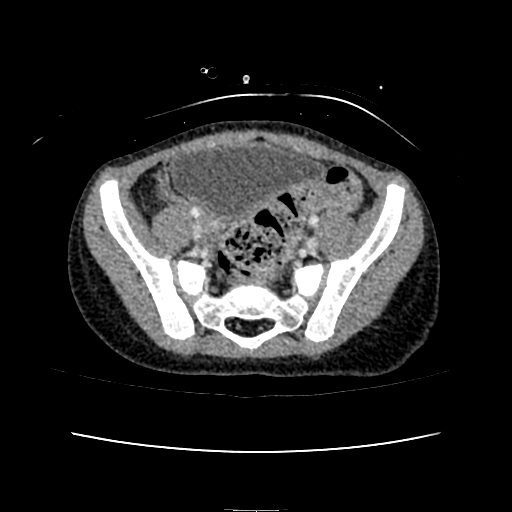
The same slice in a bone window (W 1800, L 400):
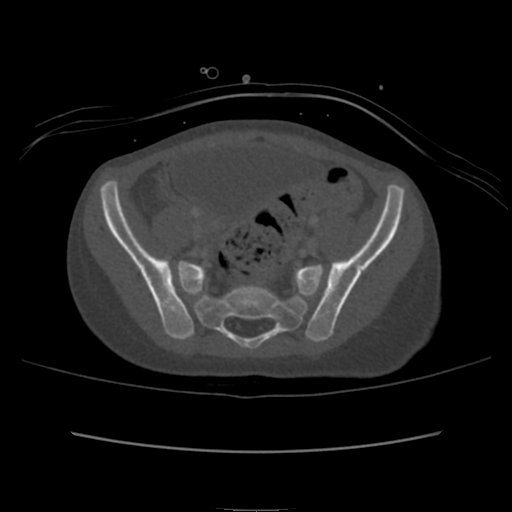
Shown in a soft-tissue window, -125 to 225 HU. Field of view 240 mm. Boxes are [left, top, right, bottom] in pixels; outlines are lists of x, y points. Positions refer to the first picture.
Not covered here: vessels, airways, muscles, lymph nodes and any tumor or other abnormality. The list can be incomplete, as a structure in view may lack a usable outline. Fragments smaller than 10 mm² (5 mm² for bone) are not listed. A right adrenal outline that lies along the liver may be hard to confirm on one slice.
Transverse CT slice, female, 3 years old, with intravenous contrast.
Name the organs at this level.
Urinary bladder, rectum and large intestine.
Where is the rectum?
Outline 241,221 255,224 279,240 286,254 285,262 279,269 260,277 237,277 228,275 220,269 216,261 218,242 230,227.
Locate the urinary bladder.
Outline 247,142 269,144 316,160 323,165 324,175 318,181 278,191 232,218 214,215 174,185 171,163 177,154.
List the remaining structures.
Large intestine: outline 333,165 346,166 359,178 362,187 361,203 356,210 350,212 338,207 309,212 305,217 295,253 288,259 281,240 248,216 261,204 283,191 321,182 326,177 327,169
Bones: outline 109,180 117,183 123,213 136,239 149,254 166,259 169,263 176,293 185,305 193,323 193,333 184,339 172,337 164,330 160,314 145,280 106,224 100,187; [177, 261, 205, 294]; outline 241,286 264,288 282,302 296,295 300,296 307,305 302,323 294,331 279,332 256,347 249,348 241,346 200,321 194,305 204,294 213,299 221,299 233,289 with a hole 230,315 245,318 271,317 276,320 276,324 269,331 256,337 242,338 224,327 223,320; [295, 264, 323, 295]; outline 390,184 395,184 404,191 397,230 385,249 361,273 351,289 337,316 332,334 326,339 314,341 306,335 306,329 323,294 331,265 337,260 347,259 365,243 380,217 387,187
Skin surface: outline 225,120 279,120 301,124 397,168 416,186 429,210 437,237 440,303 429,335 399,368 370,378 170,374 125,359 103,343 87,325 70,287 67,254 74,211 88,181 100,167 115,158 184,130